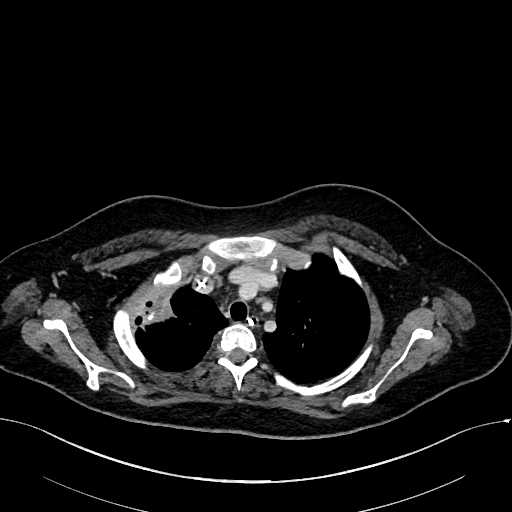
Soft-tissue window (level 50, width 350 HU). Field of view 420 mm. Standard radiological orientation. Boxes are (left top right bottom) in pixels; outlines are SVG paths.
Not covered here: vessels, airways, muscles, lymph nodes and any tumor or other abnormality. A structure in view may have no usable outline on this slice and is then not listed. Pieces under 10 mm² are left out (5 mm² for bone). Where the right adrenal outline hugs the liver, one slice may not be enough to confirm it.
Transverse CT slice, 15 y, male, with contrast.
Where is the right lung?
Outline M187 286L198 294L208 296L226 320V325L212 335L209 346L194 365L179 370L164 369L155 365L144 354L138 346L136 333L139 329L145 333L154 324L177 318L172 307V299L181 288Z; area 29.5 cm².
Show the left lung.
Outline M317 254L328 258L335 265L336 272L353 281L362 292L369 312V327L361 348L342 369L312 381H297L275 367L264 348L262 337L274 332L278 326L276 308L284 275L290 270H307Z; area 62.9 cm².
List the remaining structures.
- Vertebral canal: outline M237 348L245 352V359L243 362L232 361L230 358L232 350Z
- Esophagus: outline M251 313L258 314L263 318L261 331L255 332L245 325L244 322L248 315Z; area 2.0 cm²
- Bone: outline M55 319H60L66 325L67 332L73 344L79 352L93 364L104 369L99 371L97 374L98 387L96 389L90 387L87 384L89 373L86 365L74 351L64 333L57 328L48 329L44 327L43 323L45 320Z; outline M120 311L128 316L130 331L134 343L143 357V367L135 364L127 356L116 337L114 331V320L117 313Z; outline M118 372L125 374L132 381L133 385L132 386L121 376L118 375Z; outline M175 263L179 266L180 271V277L176 282H154V279L157 275L165 273Z; (202 256 214 272); outline M255 236L273 241L275 244L271 251L263 256L239 258L234 256H222L210 249L209 247L211 243L217 240L242 237L252 238Z; outline M251 357L255 358L257 363L243 375L240 386L238 388L233 374L225 366L220 364L218 360L220 358H225L235 366L240 367Z; outline M237 324L247 328L253 335L255 340V348L253 350L247 351L238 345L227 351L222 349L221 341L224 331L227 328Z; (271 260 276 269); outline M368 348L370 349L369 353L361 367L349 379L332 389L320 393L303 394L284 385H281L276 379V376H280L296 387L311 388L314 386H318L343 373Z; outline M334 248L337 249L345 257L356 272L360 282H358L353 277L341 272L334 258Z; outline M418 328L429 330L432 333V336L427 339L419 337L412 342L407 350L405 357L391 370L388 376L377 387L374 394V399L368 402L359 401L351 402L344 405V401L349 396L366 392L373 388L379 382L386 372L402 356L408 346L412 333L414 330Z
- Body surface (skin): outline M318 184H350L386 196L438 240L476 264L510 302V353L490 373L455 387L402 417L354 433L320 439H268L241 433H211L125 421L83 407L41 383L1 370V258L53 236L111 204L135 196L159 194L214 207H242Z